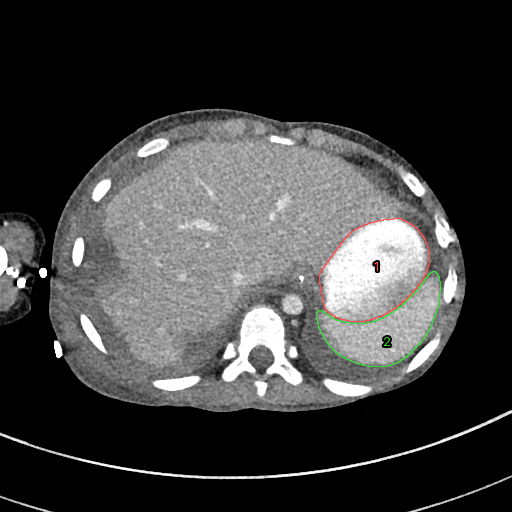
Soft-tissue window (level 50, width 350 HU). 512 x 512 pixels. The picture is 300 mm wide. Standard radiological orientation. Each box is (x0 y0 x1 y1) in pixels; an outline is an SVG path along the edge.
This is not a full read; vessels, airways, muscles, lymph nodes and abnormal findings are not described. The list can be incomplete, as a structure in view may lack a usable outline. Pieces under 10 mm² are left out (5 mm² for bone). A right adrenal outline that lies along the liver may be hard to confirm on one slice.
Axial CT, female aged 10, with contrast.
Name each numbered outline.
1: stomach
2: spleen
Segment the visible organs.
Spinal canal: (249 346 273 368)
Esophagus: (292 265 314 291)
Liver: outline M195 140L256 142L326 152L353 166L387 191L399 204L400 212L396 216L379 217L349 229L318 269L304 261H296L276 281L251 287L227 327L190 339L179 363L151 366L127 350L96 300L98 288L120 270L104 228L103 213L108 201L122 188L177 147Z
Spleen: outline M432 271L438 274L440 281L435 316L421 342L400 361L387 366L362 365L339 355L324 339L316 318L318 310L344 322L366 323L377 320L400 306Z
Stomach: outline M397 217L416 227L427 243L429 264L420 283L399 305L373 319L349 321L330 314L322 300L321 269L352 230L370 222Z
Bones: (72 238 83 265); outline M82 315H84L91 322V324L99 335L104 351L98 348L88 337L81 324Z; (92 180 110 200); outline M158 139H163L167 142L162 149L145 156H141L138 154V152L145 145Z; (154 376 198 390); outline M262 307L272 310L281 321L284 342L283 356L299 373L301 378L296 384L287 381L279 373L267 372L275 359L271 349L263 343H257L248 353L247 361L254 369L253 372L243 370L228 381L223 377L226 368L240 355L238 350L241 343L240 333L246 315L252 310Z; (224 344 234 358); (256 381 266 395); (270 136 291 144); (290 348 295 355); (325 379 369 396); (404 174 424 195); outline M433 340H438V342L432 352L417 367L408 371V367L415 356Z; (436 220 452 246); (443 267 456 302)
Skin surface: outline M205 108L240 110L290 122L318 121L352 128L390 147L421 175L455 229L465 268L463 302L453 331L438 357L421 375L380 395L340 407L312 411H209L193 407L146 406L107 397L75 375L56 349L42 284L37 286L27 312L19 319L1 325V212L25 214L50 230L83 177L122 139L163 116Z